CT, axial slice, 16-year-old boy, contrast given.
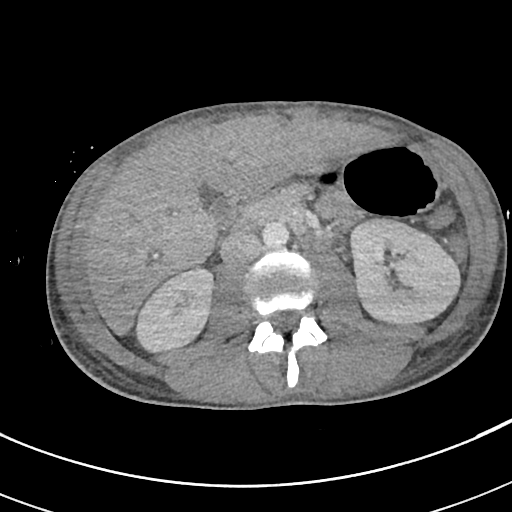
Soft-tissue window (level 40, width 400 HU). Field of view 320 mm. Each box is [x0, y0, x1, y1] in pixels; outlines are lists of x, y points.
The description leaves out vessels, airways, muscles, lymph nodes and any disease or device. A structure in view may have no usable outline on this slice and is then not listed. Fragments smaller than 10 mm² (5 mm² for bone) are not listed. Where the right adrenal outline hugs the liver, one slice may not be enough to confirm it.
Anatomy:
[{"structure": "liver", "location": ["outline 268,114 278,114 289,121 317,118 364,124 391,130 397,139 349,153 316,173 294,174 268,181 244,197 226,195 202,183 198,187 198,197 215,232 212,250 201,263 165,277 140,302 130,329 122,335 116,334 100,313 90,289 87,244 96,212 117,170 134,153 157,142 210,126"]},
{"structure": "right kidney", "location": ["outline 198,269 207,270 212,276 209,311 203,327 192,340 181,346 158,352 149,350 140,342 137,335 138,318 143,307 169,279"]},
{"structure": "gallbladder", "location": ["outline 216,198 225,198 228,200 232,204 235,211 235,218 233,222 225,229 216,228 210,220 209,207"]},
{"structure": "pancreas", "location": ["outline 295,183 304,184 311,188 311,191 304,197 305,212 303,223 305,231 301,235 298,235 287,223 281,220 273,220 265,225 257,226 245,219 242,213 246,207"]},
{"structure": "duodenum", "location": ["[256, 183, 278, 197]"]},
{"structure": "small intestine", "location": ["outline 306,234 319,234 323,236 329,236 331,238 330,248 325,252 311,252 302,248 299,244 300,240", "outline 324,189 332,189 341,192 349,202 363,215 362,219 354,224 345,233 340,231 331,222 318,213 314,208 314,204 318,196"]},
{"structure": "stomach", "location": ["outline 392,144 413,147 437,174 440,194 436,203 425,213 408,218 372,215 359,209 342,191 315,184 315,177 321,172 338,168 347,159 366,150"]},
{"structure": "left kidney", "location": ["outline 371,219 395,220 425,233 454,261 460,285 451,302 440,313 414,323 388,323 377,319 363,307 357,290 351,234 355,226"]},
{"structure": "large intestine", "location": ["outline 442,204 446,204 453,208 456,215 455,219 447,227 443,229 432,229 427,227 425,222 427,215", "outline 455,233 461,234 464,237 467,244 467,255 463,262 459,262 456,259 452,247 451,236"]},
{"structure": "skeleton", "location": ["outline 262,322 269,323 272,330 282,338 283,344 279,351 260,352 251,351 249,349 249,345 254,337 256,328", "outline 282,250 292,252 303,258 308,264 308,271 304,273 298,269 288,267 283,264 273,265 267,268 262,268 260,270 254,268 255,265 267,254", "outline 307,293 310,294 311,299 304,307 300,309 289,307 284,309 276,309 270,313 262,314 256,308 257,300 267,302 274,297 283,294 299,297", "outline 304,317 312,318 326,337 322,342 316,345 304,345 294,352 298,367 298,375 295,384 293,386 290,386 288,384 288,355 293,346 292,338 299,329 300,321"]},
{"structure": "outer skin contour", "location": ["outline 260,100 326,100 391,112 451,140 483,172 501,205 504,221 506,267 503,290 487,333 451,370 403,393 357,403 204,409 145,403 119,395 88,376 62,348 54,334 48,310 46,260 58,212 81,173 123,140 169,116 214,104"]}]